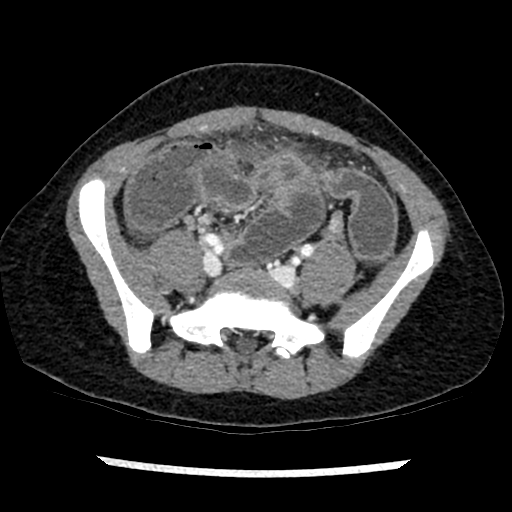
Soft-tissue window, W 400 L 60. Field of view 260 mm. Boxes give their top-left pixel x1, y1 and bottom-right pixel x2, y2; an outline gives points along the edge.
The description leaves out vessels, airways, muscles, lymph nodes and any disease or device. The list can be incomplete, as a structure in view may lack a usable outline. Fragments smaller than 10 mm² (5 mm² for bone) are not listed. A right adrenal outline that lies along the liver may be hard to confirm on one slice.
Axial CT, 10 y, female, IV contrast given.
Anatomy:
Small bowel at outline [232, 138, 238, 138, 257, 150, 286, 150, 298, 155, 313, 170, 325, 201, 325, 217, 314, 231, 286, 252, 260, 264, 231, 265, 224, 262, 223, 256, 231, 239, 269, 206, 273, 194, 264, 191, 234, 214, 217, 211, 203, 200, 200, 170, 217, 158]. Large bowel at outline [182, 139, 211, 140, 219, 147, 217, 154, 198, 169, 201, 187, 199, 198, 171, 227, 150, 235, 136, 233, 128, 227, 124, 217, 126, 183, 155, 151, 169, 142]; outline [335, 168, 353, 168, 369, 175, 385, 188, 393, 202, 397, 217, 397, 236, 392, 253, 381, 263, 363, 263, 354, 254, 349, 235, 353, 200, 351, 197, 335, 198, 320, 181, 320, 176, 324, 172]. Bone: outline [92, 180, 99, 180, 104, 186, 105, 229, 115, 265, 133, 294, 153, 314, 149, 347, 143, 352, 135, 351, 129, 344, 126, 318, 114, 280, 106, 263, 82, 226, 80, 191, 85, 184]; outline [223, 292, 281, 302, 296, 318, 314, 325, 323, 337, 320, 341, 306, 344, 284, 357, 272, 344, 274, 333, 267, 329, 225, 327, 219, 333, 219, 345, 191, 341, 176, 333, 170, 322, 172, 317, 194, 310]; outline [423, 230, 427, 232, 431, 242, 433, 252, 431, 265, 410, 280, 398, 292, 381, 320, 369, 347, 358, 356, 352, 357, 347, 355, 344, 352, 344, 334, 346, 330, 365, 315, 391, 289, 405, 269, 412, 255, 418, 234]. Body surface (skin): outline [230, 62, 299, 66, 347, 84, 381, 109, 445, 177, 493, 262, 503, 296, 503, 315, 493, 349, 482, 370, 472, 380, 437, 398, 382, 415, 283, 427, 242, 428, 161, 417, 90, 397, 54, 381, 26, 362, 1, 300, 1, 229, 91, 134, 137, 97, 177, 74].